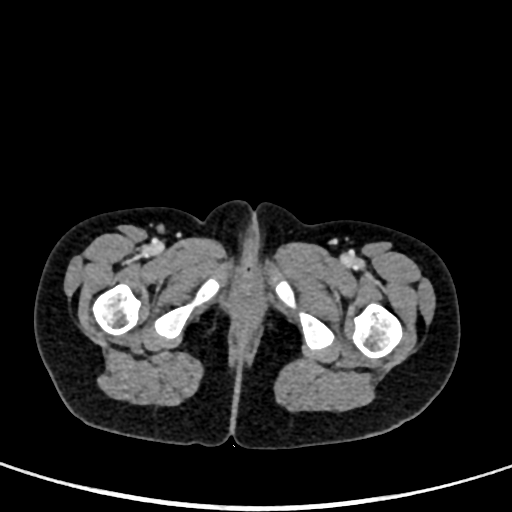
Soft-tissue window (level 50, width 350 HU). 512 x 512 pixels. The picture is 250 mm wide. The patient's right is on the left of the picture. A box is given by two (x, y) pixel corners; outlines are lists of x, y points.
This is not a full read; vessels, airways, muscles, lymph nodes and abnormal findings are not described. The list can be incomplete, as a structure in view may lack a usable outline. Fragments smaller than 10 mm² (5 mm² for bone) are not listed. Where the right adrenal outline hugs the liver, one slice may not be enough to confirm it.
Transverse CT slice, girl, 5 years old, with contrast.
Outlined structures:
Right proximal femur: (93, 285)-(139, 334)
Left proximal femur: (353, 304)-(400, 357)
Other bones: outline (210, 280) (213, 280) (217, 283) (217, 290) (208, 299) (196, 304) (191, 309) (178, 334) (174, 337) (166, 337) (161, 335) (156, 330) (157, 320) (165, 314) (177, 308) (191, 304) (195, 300) (201, 288); (276, 282)-(293, 305); (300, 314)-(333, 349)
Outer skin contour: outline (230, 201) (245, 201) (254, 209) (260, 202) (275, 204) (307, 225) (357, 220) (386, 226) (418, 239) (440, 257) (457, 295) (460, 340) (449, 379) (423, 411) (374, 437) (296, 450) (249, 450) (240, 446) (232, 436) (215, 446) (141, 439) (86, 425) (72, 414) (44, 366) (34, 334) (36, 291) (55, 244) (78, 223) (105, 212) (160, 206) (192, 213) (203, 220) (210, 210)